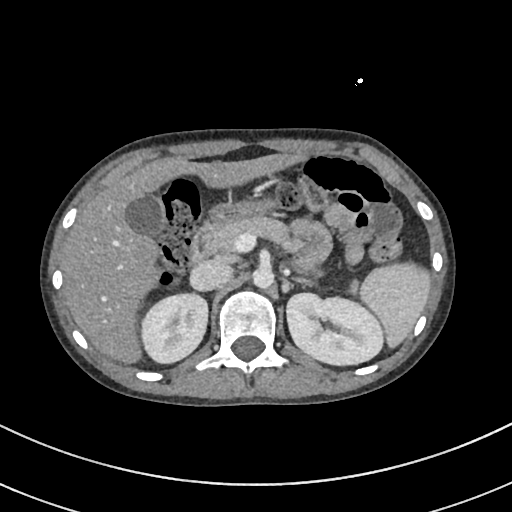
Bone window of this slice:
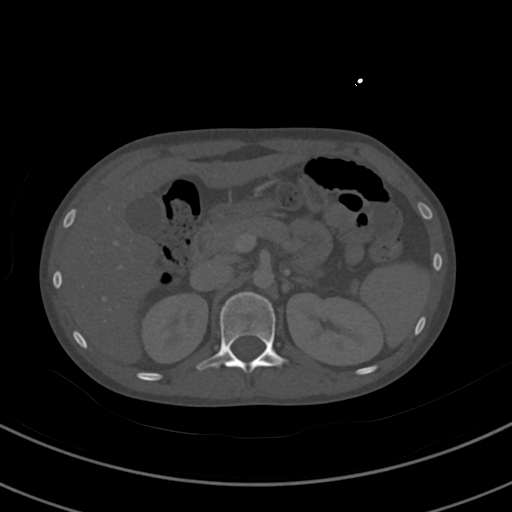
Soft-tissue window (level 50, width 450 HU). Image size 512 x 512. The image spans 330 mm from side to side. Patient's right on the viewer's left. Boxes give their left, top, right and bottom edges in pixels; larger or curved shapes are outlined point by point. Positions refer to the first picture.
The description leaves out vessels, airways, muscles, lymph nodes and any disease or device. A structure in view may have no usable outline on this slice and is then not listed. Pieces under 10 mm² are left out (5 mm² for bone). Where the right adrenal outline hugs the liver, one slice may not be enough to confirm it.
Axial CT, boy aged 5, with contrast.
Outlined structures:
Spinal canal: left=233, top=336, right=262, bottom=358
Liver: outline (290, 154) (306, 157) (236, 185) (213, 186) (191, 172) (128, 198) (121, 209) (125, 228) (134, 236) (153, 240) (156, 244) (155, 283) (141, 299) (136, 311) (140, 357) (132, 362) (123, 362) (105, 354) (90, 341) (68, 305) (61, 252) (76, 219) (94, 197) (129, 174) (160, 161) (217, 163)
Gallbladder: left=123, top=194, right=164, bottom=237
Spleen: outline (405, 262) (422, 266) (429, 274) (430, 285) (423, 307) (413, 325) (396, 346) (389, 347) (385, 329) (361, 299) (360, 288) (365, 278) (375, 268)
Stomach: outline (267, 198) (273, 200) (275, 205) (272, 208) (257, 215) (242, 217) (225, 223) (216, 223) (210, 216) (210, 210) (214, 206) (241, 201) (258, 201)
Pancreas: outline (258, 217) (272, 218) (281, 222) (287, 229) (289, 235) (301, 242) (301, 246) (296, 251) (289, 251) (282, 245) (253, 231) (243, 231) (239, 233) (233, 243) (234, 249) (231, 251) (221, 250) (217, 246) (216, 230) (220, 226) (238, 220); left=349, top=279, right=358, bottom=294
Duodenum: left=192, top=223, right=215, bottom=261
Small intestine: left=289, top=218, right=332, bottom=277; outline (314, 155) (348, 158) (372, 168) (384, 180) (391, 200) (401, 212) (403, 221) (399, 233) (382, 238) (374, 236) (367, 241) (363, 245) (363, 256) (355, 265) (346, 263) (344, 244) (337, 230) (325, 220) (325, 212) (336, 200) (337, 194) (323, 189) (303, 170) (305, 161)
Large intestine: outline (179, 177) (190, 178) (198, 184) (203, 212) (193, 236) (188, 271) (178, 285) (163, 289) (158, 286) (158, 269) (161, 262) (157, 241) (164, 231) (166, 214) (160, 194) (172, 179); left=275, top=175, right=328, bottom=211; left=368, top=236, right=402, bottom=262
Left adrenal gland: left=292, top=276, right=311, bottom=284
Right kidney: outline (183, 293) (194, 293) (205, 300) (207, 304) (205, 331) (198, 344) (188, 354) (171, 363) (160, 363) (152, 359) (146, 351) (142, 338) (142, 323) (146, 313) (157, 302)
Left kidney: outline (297, 293) (309, 293) (322, 299) (344, 298) (360, 304) (381, 327) (383, 342) (378, 352) (365, 361) (351, 365) (326, 363) (304, 352) (290, 334) (286, 315) (288, 301)
Skeleton: left=52, top=270, right=62, bottom=288; left=63, top=209, right=76, bottom=227; left=73, top=331, right=87, bottom=348; left=136, top=372, right=161, bottom=381; outline (240, 292) (258, 294) (271, 304) (275, 316) (272, 348) (286, 361) (279, 366) (258, 366) (251, 371) (228, 367) (223, 363) (217, 367) (210, 366) (199, 370) (196, 367) (199, 363) (219, 351) (222, 307) (230, 297) with a hole (244, 334) (256, 335) (265, 344) (265, 349) (248, 363) (238, 359) (230, 349) (233, 341); left=355, top=365, right=377, bottom=374; left=414, top=316, right=425, bottom=335; left=417, top=202, right=432, bottom=219; left=433, top=253, right=442, bottom=270
Outer skin contour: outline (214, 128) (330, 128) (364, 134) (389, 149) (433, 193) (443, 208) (453, 241) (453, 295) (449, 312) (436, 338) (403, 374) (377, 389) (336, 401) (205, 407) (162, 403) (119, 393) (91, 377) (68, 354) (48, 319) (40, 285) (42, 248) (56, 210) (92, 167) (122, 146) (157, 134)